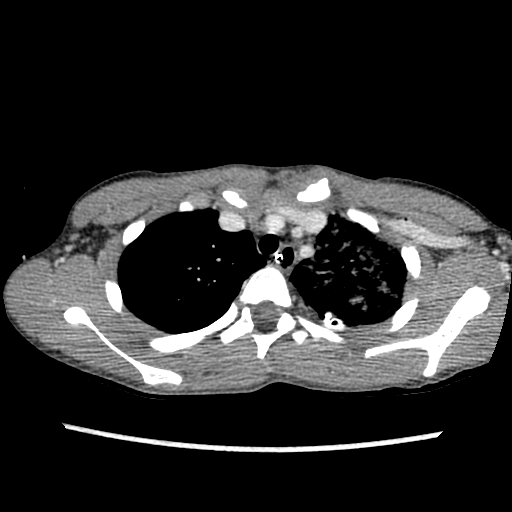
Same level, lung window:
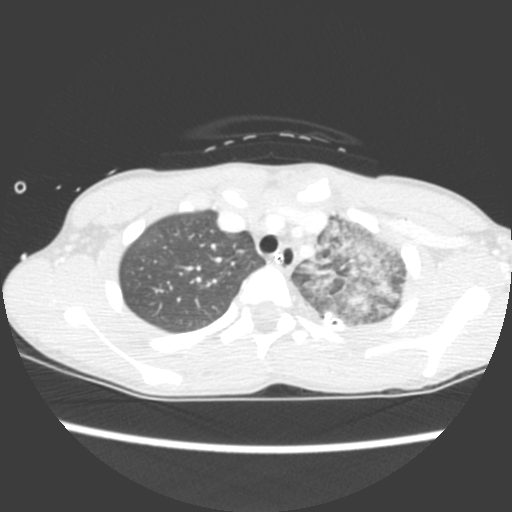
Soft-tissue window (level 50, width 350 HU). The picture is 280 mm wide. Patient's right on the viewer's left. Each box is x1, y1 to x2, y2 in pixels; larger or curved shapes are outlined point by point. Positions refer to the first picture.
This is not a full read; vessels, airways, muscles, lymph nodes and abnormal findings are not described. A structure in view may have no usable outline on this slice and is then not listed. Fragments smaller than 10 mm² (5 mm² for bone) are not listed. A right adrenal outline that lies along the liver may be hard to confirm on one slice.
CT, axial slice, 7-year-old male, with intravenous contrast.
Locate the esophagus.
At x1=273 y1=245 x2=296 y2=270; area 1.4 cm².
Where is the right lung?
Outline [207, 208, 217, 212, 217, 223, 222, 230, 248, 230, 251, 233, 257, 251, 257, 268, 242, 282, 220, 317, 192, 331, 169, 333, 139, 318, 126, 306, 118, 282, 118, 264, 124, 250, 152, 222, 168, 214]; area 37.7 cm².
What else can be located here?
- Vertebral canal: x1=254 y1=304 x2=278 y2=327
- Left lung: outline [335, 213, 395, 245, 405, 264, 407, 282, 401, 305, 381, 323, 349, 327, 329, 312, 322, 318, 314, 316, 293, 294, 280, 265, 282, 250, 286, 247, 301, 257, 309, 256, 313, 251, 314, 236, 325, 225, 328, 216]; area 29.3 cm²
- Bone: outline [75, 306, 80, 307, 97, 330, 120, 351, 132, 359, 145, 365, 171, 371, 177, 374, 181, 378, 181, 381, 178, 384, 167, 381, 151, 384, 144, 381, 140, 371, 132, 363, 103, 341, 93, 329, 83, 323, 71, 324, 66, 320, 63, 314, 68, 308]; x1=105 y1=282 x2=121 y2=311; x1=123 y1=221 x2=144 y2=243; outline [232, 304, 234, 304, 237, 309, 237, 313, 233, 320, 224, 327, 214, 330, 202, 336, 193, 345, 177, 349, 172, 352, 160, 351, 152, 345, 152, 342, 158, 338, 194, 332, 207, 327, 222, 317, 229, 310]; x1=180 y1=202 x2=192 y2=210; outline [245, 307, 249, 309, 253, 327, 250, 331, 246, 331, 242, 335, 227, 343, 223, 342, 220, 335, 241, 318, 242, 310]; x1=223 y1=191 x2=244 y2=209; x1=240 y1=267 x2=290 y2=306; outline [284, 313, 287, 313, 291, 316, 291, 318, 295, 322, 294, 325, 285, 333, 276, 338, 268, 346, 262, 358, 258, 357, 257, 344, 254, 340, 253, 335, 269, 335, 276, 332, 278, 330, 277, 324, 279, 319]; x1=293 y1=331 x2=306 y2=343; x1=297 y1=178 x2=329 y2=202; outline [300, 318, 320, 327, 327, 328, 339, 339, 336, 341, 331, 341, 321, 336, 315, 338, 300, 322]; outline [349, 210, 361, 212, 370, 216, 375, 220, 378, 228, 374, 231, 358, 221, 353, 220, 348, 215]; outline [473, 287, 484, 290, 489, 296, 487, 307, 463, 325, 442, 352, 435, 371, 431, 375, 424, 375, 429, 356, 428, 351, 419, 346, 396, 348, 367, 357, 365, 355, 366, 350, 371, 348, 423, 338, 435, 333, 456, 302, 468, 289]; outline [413, 299, 416, 300, 416, 306, 410, 318, 399, 329, 392, 330, 391, 328, 394, 325, 393, 319, 397, 311, 406, 302]; x1=401 y1=247 x2=420 y2=277
- Body surface (skin): outline [225, 164, 318, 164, 360, 176, 416, 180, 456, 194, 510, 230, 510, 301, 489, 357, 473, 369, 413, 389, 339, 393, 279, 384, 244, 394, 164, 396, 136, 391, 70, 367, 42, 353, 14, 327, 2, 301, 5, 281, 23, 260, 56, 237, 72, 206, 88, 189, 125, 172, 195, 170]